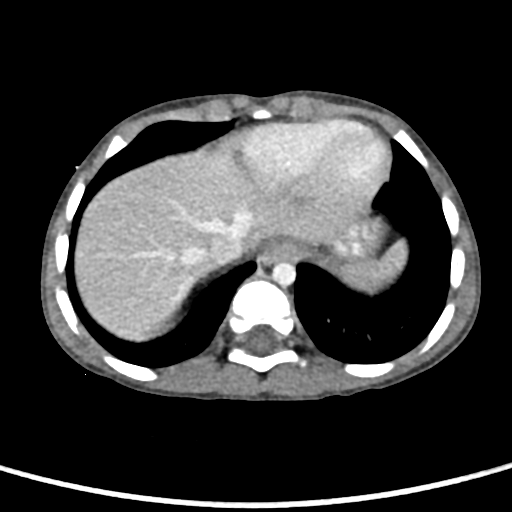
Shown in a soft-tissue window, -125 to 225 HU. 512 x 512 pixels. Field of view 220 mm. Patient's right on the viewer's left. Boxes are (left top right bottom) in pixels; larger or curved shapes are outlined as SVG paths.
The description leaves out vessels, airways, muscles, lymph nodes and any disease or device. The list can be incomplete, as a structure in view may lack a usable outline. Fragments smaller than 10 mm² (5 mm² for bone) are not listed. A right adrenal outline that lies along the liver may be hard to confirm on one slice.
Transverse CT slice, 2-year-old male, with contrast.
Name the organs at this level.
Spinal canal, right lung, left lung, heart, esophagus, liver, spleen and stomach.
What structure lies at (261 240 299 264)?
Esophagus.
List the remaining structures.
Spinal canal: (248 326 277 354)
Right lung: outline M248 263L254 265L253 270L236 286L227 309L206 346L193 355L163 365L132 363L108 350L85 325L72 300L69 287L71 272L79 302L96 325L118 340L145 344L174 332L186 320L198 298L208 287Z; outline M161 122L224 123L228 127L222 133L206 139L195 147L166 153L112 177L93 194L80 212L85 192L100 169L140 133Z
Left lung: outline M394 143L422 168L441 206L449 234L447 291L434 323L412 347L384 361H345L323 351L304 326L296 309L298 268L302 265L318 268L342 290L369 301L389 296L398 287L412 260V238L397 216L386 205L377 203L392 176Z
Heart: outline M339 120L368 126L383 135L389 145L390 168L386 178L377 186L367 207L352 217H333L297 199L270 197L259 187L247 164L219 155L211 147L220 138L263 123Z
Liver: outline M202 150L243 164L260 191L270 199L295 200L329 218H356L357 221L341 231L331 243L277 234L264 240L251 255L245 254L240 237L216 236L209 243L208 251L217 268L192 283L171 318L147 337L130 339L120 336L93 316L78 287L75 261L83 217L100 191L115 179L165 158Z
Spleen: outline M400 238H404L406 243L405 261L399 273L387 285L373 292H368L352 287L340 277L338 268L341 265L366 260H378Z
Stomach: (330 215 390 262)
Bones: (55 235 68 271); (56 290 77 333); (66 183 84 219); outline M106 357H111L128 364L146 368L151 371L155 375V377L150 380H140L130 377L112 367L105 360Z; (106 136 126 157); outline M235 349L241 350L245 354L260 358L270 356L281 351L291 350L297 356V360L280 362L264 371H258L248 365L232 361L229 358V355Z; (230 281 292 334); (254 110 269 117); (346 363 392 377); outline M401 130L409 137L420 151L426 161V165L420 162L394 137Z; outline M450 304L453 305V313L449 323L437 340L423 351L422 350L428 341V337L431 331L445 308Z; (442 197 458 233); (451 250 464 286)
Skin surface: outline M295 90L344 94L389 110L414 131L448 176L471 225L480 266L478 309L462 341L431 367L396 383L348 395L299 401L157 395L114 381L74 360L60 346L47 324L41 300V265L44 241L56 204L92 150L122 121L173 100L208 94L265 95Z